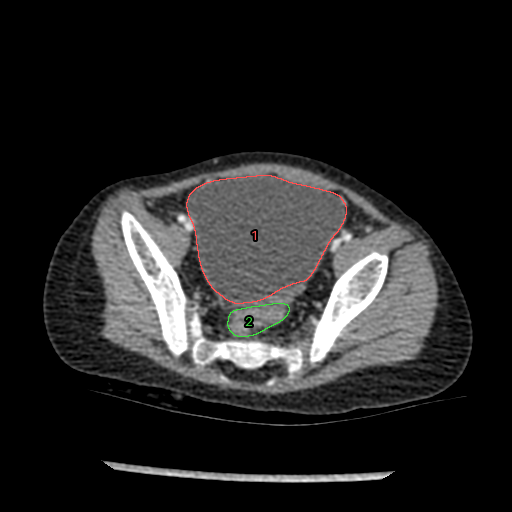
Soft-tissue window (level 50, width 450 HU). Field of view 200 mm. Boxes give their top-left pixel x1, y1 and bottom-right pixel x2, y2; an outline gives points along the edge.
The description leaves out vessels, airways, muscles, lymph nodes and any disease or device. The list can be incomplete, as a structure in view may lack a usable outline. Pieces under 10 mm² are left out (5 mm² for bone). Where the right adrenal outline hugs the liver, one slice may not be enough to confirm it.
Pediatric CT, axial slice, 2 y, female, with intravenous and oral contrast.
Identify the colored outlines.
1: urinary bladder
2: large intestine
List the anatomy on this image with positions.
| Label | Position |
|---|---|
| Urinary bladder | outline [256, 175, 271, 175, 333, 192, 345, 203, 346, 214, 306, 280, 283, 287, 257, 301, 234, 303, 216, 292, 202, 271, 186, 202, 189, 194, 206, 182]; 23.0 cm² |
| Large intestine | x1=227 y1=303 x2=289 y2=336; 2.3 cm² |
| Bones | outline [125, 212, 138, 222, 157, 246, 175, 272, 185, 297, 183, 313, 187, 347, 179, 354, 175, 354, 169, 348, 163, 336, 154, 301, 129, 254, 121, 222]; x1=190 y1=315 x2=200 y2=336; outline [200, 338, 206, 342, 214, 342, 217, 344, 224, 342, 258, 342, 270, 348, 296, 348, 301, 352, 301, 364, 298, 369, 290, 371, 285, 367, 284, 362, 276, 357, 270, 357, 260, 365, 253, 367, 244, 367, 229, 358, 217, 357, 205, 364, 199, 365, 193, 357, 193, 347]; x1=267 y1=380 x2=273 y2=385; outline [373, 252, 387, 258, 386, 273, 381, 287, 372, 301, 343, 327, 340, 335, 334, 339, 324, 356, 311, 361, 310, 351, 314, 334, 336, 282, 352, 266] |
| Skin surface | outline [236, 152, 285, 152, 334, 166, 388, 198, 431, 237, 457, 279, 471, 320, 469, 356, 451, 385, 427, 399, 393, 407, 335, 415, 292, 415, 202, 403, 138, 381, 100, 381, 62, 359, 48, 336, 44, 321, 44, 284, 56, 245, 76, 215, 101, 190, 122, 180, 166, 172] |